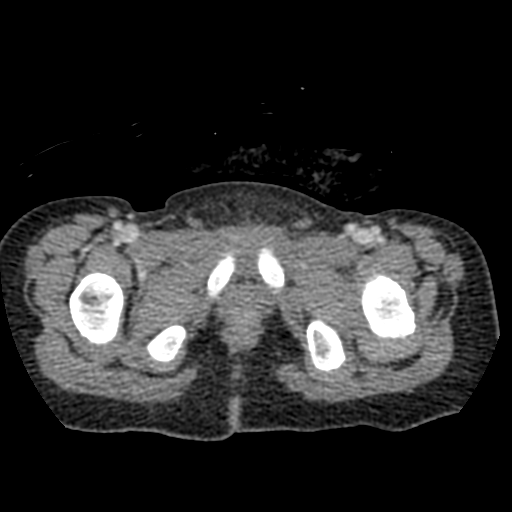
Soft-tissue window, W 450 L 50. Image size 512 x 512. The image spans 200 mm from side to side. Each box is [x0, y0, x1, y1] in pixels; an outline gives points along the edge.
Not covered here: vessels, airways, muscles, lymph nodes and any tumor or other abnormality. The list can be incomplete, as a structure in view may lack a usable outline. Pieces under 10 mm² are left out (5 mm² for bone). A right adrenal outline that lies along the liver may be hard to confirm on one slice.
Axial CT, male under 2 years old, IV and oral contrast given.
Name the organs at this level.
Upper right femur and upper left femur.
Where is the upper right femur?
Outline 91,273 103,273 110,276 123,292 123,306 116,335 111,341 102,344 91,343 79,334 69,308 69,298 72,292 83,277.
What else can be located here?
Upper left femur: outline 378,275 386,276 401,286 415,314 415,328 412,333 405,337 382,338 374,333 366,318 360,299 361,288 366,279
Remaining bones: [147, 325, 185, 361]; [208, 255, 233, 295]; [258, 249, 284, 287]; [306, 320, 345, 371]
Body surface (skin): outline 244,171 317,181 348,203 363,209 407,209 439,216 458,225 474,239 489,269 498,324 489,359 472,391 458,408 443,417 402,430 350,427 312,432 268,431 210,441 142,432 89,432 76,429 58,417 34,383 1,306 5,302 0,271 1,232 30,210 55,200 104,195 148,207 199,182